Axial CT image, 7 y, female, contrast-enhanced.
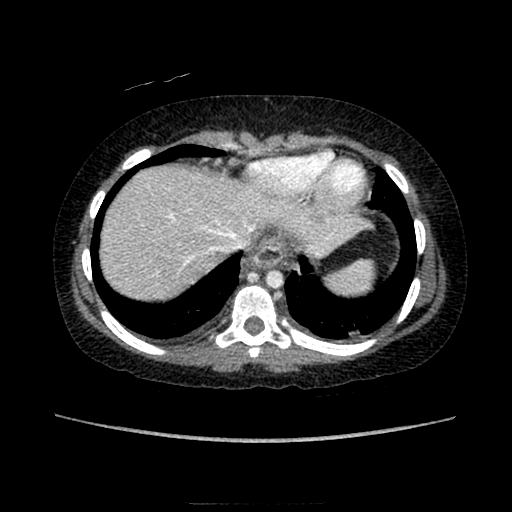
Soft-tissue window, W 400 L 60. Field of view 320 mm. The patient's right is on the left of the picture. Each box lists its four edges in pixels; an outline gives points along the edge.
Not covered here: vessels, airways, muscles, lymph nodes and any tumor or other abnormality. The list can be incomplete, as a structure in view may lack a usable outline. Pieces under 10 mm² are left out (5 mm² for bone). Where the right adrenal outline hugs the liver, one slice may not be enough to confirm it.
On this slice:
[{"structure": "spinal canal", "location": ["left=245, top=318, right=263, bottom=335"]},
{"structure": "right lung", "location": ["outline (183, 144) (204, 146) (220, 153) (214, 156) (181, 156) (140, 167) (119, 188) (103, 213) (99, 229) (97, 258) (101, 275) (111, 289) (124, 298) (163, 305) (183, 294) (224, 261) (238, 255) (237, 284) (219, 311) (197, 327) (173, 337) (151, 337) (123, 324) (101, 298) (92, 276) (90, 245) (98, 211) (118, 180) (149, 158)"], "area": "26.4 cm²"},
{"structure": "left lung", "location": ["outline (379, 168) (399, 189) (413, 223) (413, 276) (400, 306) (377, 328) (367, 333) (353, 328) (344, 337) (323, 337) (292, 316) (284, 286) (292, 273) (302, 274) (302, 259) (327, 292) (347, 300) (366, 298) (392, 275) (400, 260) (400, 235) (385, 211) (370, 206)"], "area": "28.5 cm²"},
{"structure": "heart", "location": ["outline (324, 148) (354, 154) (367, 171) (369, 188) (365, 199) (344, 213) (311, 213) (250, 185) (242, 178) (243, 166) (253, 160)"], "area": "24.5 cm²"},
{"structure": "esophagus", "location": ["left=252, top=246, right=282, bottom=264"], "area": "1.8 cm²"},
{"structure": "liver", "location": ["outline (168, 164) (189, 166) (232, 180) (308, 214) (352, 214) (368, 220) (374, 227) (360, 231) (317, 258) (294, 229) (265, 221) (247, 246) (220, 261) (175, 297) (161, 301) (133, 299) (117, 292) (102, 272) (99, 248) (104, 218) (119, 191) (135, 174) (146, 168)"], "area": "75.2 cm²"},
{"structure": "spleen", "location": ["left=323, top=259, right=374, bottom=297"], "area": "5.5 cm²"},
{"structure": "bones", "location": ["left=81, top=249, right=91, bottom=279", "left=90, top=191, right=104, bottom=217", "outline (102, 312) (107, 312) (127, 332) (134, 337) (155, 348) (162, 350) (163, 353) (148, 353) (126, 343) (107, 326) (102, 317)", "outline (144, 149) (149, 150) (150, 155) (148, 157) (130, 167) (123, 167) (124, 163) (130, 156)", "outline (251, 286) (258, 286) (269, 295) (275, 313) (275, 323) (289, 337) (290, 344) (287, 347) (282, 348) (271, 341) (265, 341) (259, 345) (248, 345) (240, 340) (224, 347) (220, 347) (216, 343) (216, 337) (223, 333) (233, 321) (232, 313) (236, 296) (242, 289) with a hole (252, 314) (259, 316) (265, 326) (255, 336) (250, 335) (243, 328) (244, 321)", "left=248, top=347, right=259, bottom=357", "outline (292, 330) (301, 332) (320, 341) (334, 344) (360, 344) (367, 341) (371, 341) (372, 343) (362, 351) (349, 355) (327, 354) (304, 347) (296, 343) (292, 337)", "outline (386, 164) (393, 166) (403, 176) (407, 183) (408, 190) (406, 192) (404, 192) (389, 175) (386, 170)", "outline (415, 279) (419, 281) (418, 294) (410, 310) (400, 321) (398, 321) (412, 282)", "left=414, top=220, right=425, bottom=252"]},
{"structure": "skin surface", "location": ["outline (225, 94) (291, 94) (349, 102) (392, 121) (432, 157) (443, 173) (459, 210) (467, 254) (467, 284) (455, 328) (431, 358) (402, 373) (327, 389) (217, 390) (146, 381) (102, 365) (76, 344) (60, 311) (52, 258) (56, 219) (72, 180) (92, 151) (132, 118) (164, 104)"]}]